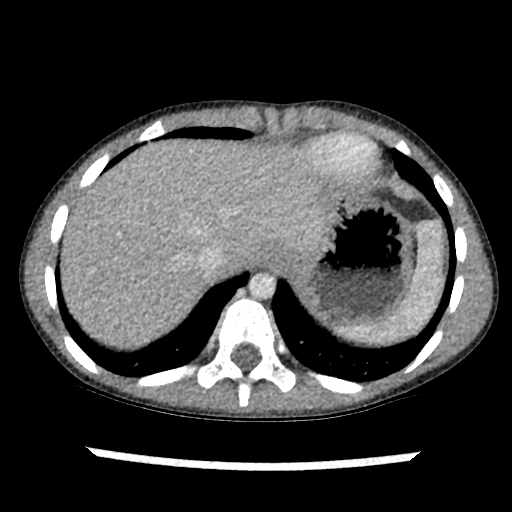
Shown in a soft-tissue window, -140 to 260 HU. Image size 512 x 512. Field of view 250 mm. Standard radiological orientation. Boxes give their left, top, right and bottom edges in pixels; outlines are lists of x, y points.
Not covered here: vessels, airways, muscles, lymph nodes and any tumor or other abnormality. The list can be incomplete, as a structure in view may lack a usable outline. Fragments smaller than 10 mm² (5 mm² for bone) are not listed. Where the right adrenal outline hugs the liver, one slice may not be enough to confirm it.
CT, axial slice, 4 y, girl, contrast-enhanced.
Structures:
[{"structure": "spinal canal", "location": ["left=231, top=341, right=261, bottom=369"]},
{"structure": "right lung", "location": ["outline (244, 275) (247, 277) (246, 281) (236, 288) (221, 308) (217, 321) (199, 352) (181, 365) (151, 373) (124, 375) (107, 369) (78, 344) (63, 318) (63, 307) (83, 337) (93, 346) (113, 354) (129, 355) (140, 352) (174, 332) (214, 287)", "left=169, top=128, right=247, bottom=139"]},
{"structure": "left lung", "location": ["outline (451, 257) (453, 265) (449, 297) (433, 331) (408, 363) (387, 375) (375, 379) (354, 379) (313, 369) (292, 353) (276, 323) (272, 300) (278, 283) (283, 282) (312, 323) (342, 346) (380, 350) (402, 344) (416, 338) (437, 312) (446, 289)", "outline (394, 150) (400, 152) (414, 161) (430, 178) (433, 187) (447, 210) (447, 214) (449, 217) (449, 228) (441, 214) (425, 194) (415, 185) (401, 176) (394, 164) (394, 159) (392, 156)"]},
{"structure": "heart", "location": ["outline (342, 129) (363, 132) (383, 145) (391, 163) (391, 174) (387, 179) (359, 190) (330, 187) (318, 178) (282, 135) (283, 132) (292, 130)"]},
{"structure": "esophagus", "location": ["left=256, top=247, right=284, bottom=271"]},
{"structure": "liver", "location": ["outline (180, 138) (232, 142) (279, 140) (290, 146) (310, 172) (335, 193) (325, 206) (319, 239) (314, 247) (261, 246) (251, 266) (210, 286) (185, 318) (170, 331) (136, 350) (116, 351) (89, 336) (66, 304) (60, 279) (64, 226) (83, 191) (117, 163) (148, 143)"]},
{"structure": "spleen", "location": ["outline (430, 218) (439, 219) (443, 227) (444, 275) (439, 297) (425, 324) (410, 337) (381, 346) (360, 345) (335, 335) (331, 328) (375, 324) (388, 319) (396, 312) (410, 289) (416, 271) (417, 238) (414, 222)", "outline (394, 176) (398, 177) (415, 190) (419, 194) (419, 197) (414, 200) (407, 200) (395, 195) (388, 186) (388, 181)"]},
{"structure": "stomach", "location": ["outline (345, 192) (375, 194) (405, 219) (412, 235) (413, 267) (407, 289) (390, 314) (372, 322) (331, 325) (313, 316) (281, 269) (286, 262) (285, 250) (307, 251) (319, 244) (328, 206) (335, 196)"]},
{"structure": "bones", "location": ["left=44, top=266, right=56, bottom=307", "left=50, top=205, right=68, bottom=242", "outline (66, 336) (68, 336) (93, 362) (97, 372) (91, 372) (86, 369) (73, 357) (65, 345) (64, 338)", "left=80, top=154, right=108, bottom=186", "left=139, top=121, right=164, bottom=140", "outline (182, 367) (194, 369) (190, 374) (184, 374) (179, 379) (166, 384) (158, 386) (143, 386) (139, 384) (139, 381) (146, 376)", "outline (241, 299) (253, 300) (265, 310) (274, 334) (275, 355) (283, 367) (295, 377) (295, 382) (289, 390) (282, 391) (274, 382) (264, 377) (254, 379) (249, 376) (262, 360) (262, 355) (260, 349) (248, 341) (237, 343) (230, 353) (230, 360) (241, 372) (240, 377) (223, 377) (208, 388) (198, 382) (197, 375) (200, 368) (209, 364) (220, 348) (219, 331) (228, 308)", "left=239, top=384, right=249, bottom=406", "left=279, top=345, right=283, bottom=351", "outline (315, 375) (328, 376) (352, 382) (359, 385) (361, 389) (355, 393) (335, 392) (324, 387)", "left=396, top=141, right=409, bottom=153", "outline (438, 331) (441, 331) (442, 333) (439, 343) (424, 360) (412, 370) (407, 372) (406, 370) (415, 361) (418, 354) (424, 346)", "left=434, top=175, right=452, bottom=205", "left=449, top=276, right=464, bottom=312", "left=455, top=227, right=466, bottom=261"]},
{"structure": "skin surface", "location": ["outline (228, 99) (277, 103) (335, 100) (357, 104) (400, 122) (433, 150) (470, 197) (489, 240) (497, 269) (495, 313) (485, 335) (470, 353) (438, 377) (383, 403) (323, 419) (265, 422) (185, 417) (130, 405) (82, 382) (58, 361) (34, 328) (20, 291) (22, 248) (40, 204) (83, 153) (123, 125) (177, 104)"]}]